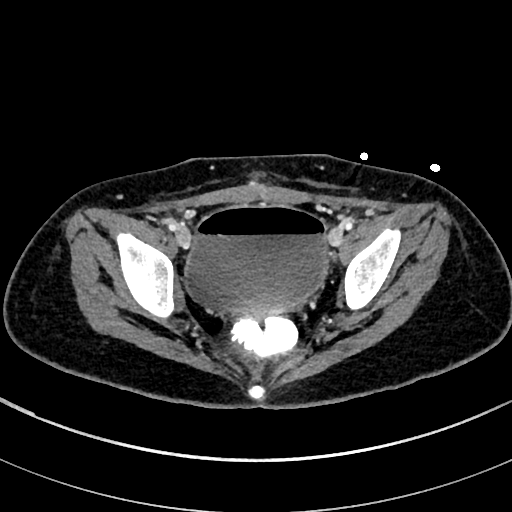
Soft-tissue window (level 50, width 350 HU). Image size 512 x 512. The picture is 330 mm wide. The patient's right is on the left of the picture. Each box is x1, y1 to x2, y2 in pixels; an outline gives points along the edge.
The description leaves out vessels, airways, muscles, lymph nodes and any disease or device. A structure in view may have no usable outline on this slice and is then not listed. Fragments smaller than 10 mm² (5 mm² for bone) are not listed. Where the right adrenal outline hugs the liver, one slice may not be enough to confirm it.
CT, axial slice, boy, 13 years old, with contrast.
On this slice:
Bladder at outline [235, 205, 283, 205, 309, 212, 322, 220, 326, 230, 327, 270, 322, 283, 309, 297, 281, 311, 241, 314, 206, 307, 190, 296, 184, 284, 184, 271, 193, 231, 210, 212]. Rectum at x1=230 y1=317 x2=298 y2=360. Bone: outline [121, 233, 130, 234, 155, 248, 171, 262, 173, 308, 168, 315, 163, 317, 152, 313, 132, 295, 121, 266, 117, 241, 117, 237]; x1=250 y1=386 x2=263 y2=397; outline [386, 229, 397, 230, 400, 235, 393, 261, 375, 295, 365, 305, 353, 309, 348, 305, 345, 295, 344, 281, 347, 268, 350, 262]. The body surface (skin) is at outline [272, 154, 325, 154, 423, 175, 438, 182, 474, 214, 510, 266, 510, 332, 483, 355, 441, 375, 398, 389, 306, 409, 216, 410, 150, 399, 64, 373, 33, 358, 13, 341, 1, 322, 1, 297, 32, 237, 74, 194, 104, 180, 163, 168, 192, 158].